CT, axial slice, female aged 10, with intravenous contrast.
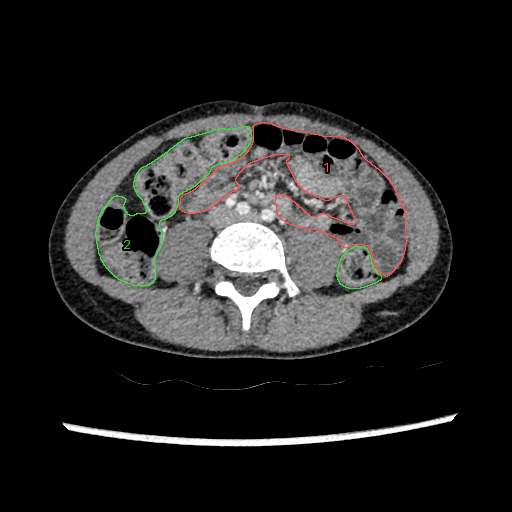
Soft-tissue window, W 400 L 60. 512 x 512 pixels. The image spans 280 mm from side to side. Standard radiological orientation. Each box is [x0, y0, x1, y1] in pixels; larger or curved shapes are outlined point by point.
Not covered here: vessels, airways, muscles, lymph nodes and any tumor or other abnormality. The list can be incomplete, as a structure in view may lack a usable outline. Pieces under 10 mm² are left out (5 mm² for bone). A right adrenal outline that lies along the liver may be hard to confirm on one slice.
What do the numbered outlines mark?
1: small intestine
2: large intestine
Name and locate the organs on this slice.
- Large intestine: outline 243,126 251,129 251,140 244,151 234,159 213,166 195,186 178,196 175,212 159,222 162,244 154,259 155,279 149,285 140,286 115,277 100,259 95,236 98,216 107,202 113,196 122,196 126,199 123,206 128,214 144,213 144,203 133,186 134,177 141,167 186,137 219,128; [336, 246, 381, 288]
- Small intestine: outline 259,122 323,136 342,136 389,179 405,211 406,238 403,257 389,275 385,276 375,268 366,245 343,247 332,235 291,225 278,216 275,197 279,193 289,197 311,216 324,213 350,224 355,222 342,195 324,200 303,190 286,163 289,157 286,154 275,154 249,163 235,179 239,188 210,208 195,213 179,208 182,194 194,189 216,168 238,159 248,150 253,140 252,126
- Skeleton: outline 241,222 260,224 272,231 279,239 283,248 287,274 298,290 294,295 291,296 288,293 288,289 284,285 285,276 277,268 257,272 241,272 231,270 212,259 210,253 214,240 228,226; outline 221,281 229,282 239,294 245,297 252,296 261,286 272,282 274,282 278,288 278,292 273,297 262,299 254,307 250,316 249,327 247,329 244,329 242,325 242,314 237,304 230,297 226,295 219,295 215,291 216,285
- Outer skin contour: outline 220,100 252,104 289,101 323,108 372,131 424,175 443,205 451,232 451,265 447,282 438,300 424,316 404,330 379,341 317,357 208,358 167,353 119,341 88,326 66,306 52,280 48,240 56,212 70,189 103,155 138,130 174,112